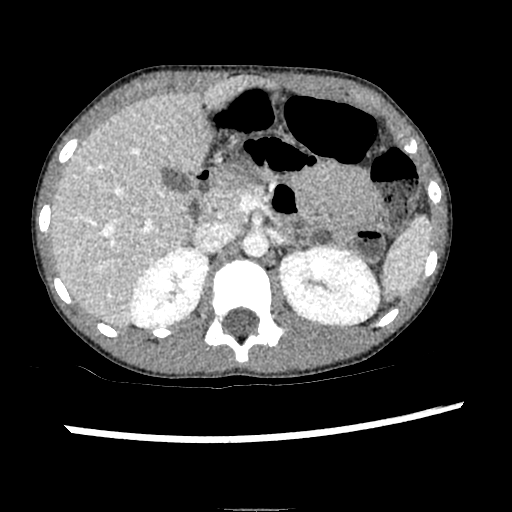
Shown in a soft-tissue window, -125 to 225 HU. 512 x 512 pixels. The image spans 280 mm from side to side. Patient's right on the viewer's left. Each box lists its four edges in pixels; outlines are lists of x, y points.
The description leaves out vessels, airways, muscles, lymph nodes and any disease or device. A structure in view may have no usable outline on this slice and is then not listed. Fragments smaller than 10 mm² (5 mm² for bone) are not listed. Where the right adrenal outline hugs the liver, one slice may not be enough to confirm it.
Transverse CT slice, boy aged 10, IV contrast given.
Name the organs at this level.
Vertebral canal, liver, gallbladder, spleen, stomach, pancreas, duodenum, small bowel, large bowel, right kidney and left kidney.
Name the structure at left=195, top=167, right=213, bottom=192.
Duodenum.
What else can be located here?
- Vertebral canal: left=222, top=307, right=257, bottom=336
- Liver: outline (243, 74) (265, 78) (281, 87) (266, 89) (252, 85) (219, 108) (204, 101) (200, 104) (204, 117) (213, 128) (201, 165) (192, 172) (171, 164) (158, 168) (160, 185) (167, 192) (185, 196) (194, 191) (198, 193) (189, 206) (192, 219) (189, 238) (141, 271) (127, 300) (128, 325) (110, 323) (94, 316) (64, 284) (51, 245) (54, 202) (73, 156) (101, 125) (137, 102) (160, 95) (194, 93)
- Gallbladder: left=160, top=166, right=193, bottom=193
- Spleen: outline (420, 214) (428, 218) (431, 228) (425, 264) (417, 281) (407, 293) (391, 301) (386, 301) (381, 289) (381, 273) (387, 253) (408, 224)
- Stomach: outline (240, 159) (248, 160) (256, 166) (257, 172) (254, 176) (248, 175) (229, 166) (224, 165) (227, 162)
- Pancreas: left=199, top=166, right=264, bottom=222
- Small bowel: outline (267, 132) (288, 136) (316, 158) (365, 170) (386, 216) (385, 249) (379, 262) (370, 264) (352, 250) (334, 244) (312, 245) (291, 253) (285, 251) (284, 239) (276, 230) (276, 219) (268, 206) (269, 196) (277, 182) (274, 179) (260, 181) (258, 166) (249, 158) (225, 161) (223, 158) (226, 141) (234, 146) (236, 134) (253, 136)
- Large bowel: left=208, top=87, right=275, bottom=134; outline (291, 93) (344, 102) (371, 114) (377, 121) (378, 134) (364, 160) (357, 164) (343, 164) (331, 158) (316, 156) (304, 148) (290, 133) (284, 121) (283, 103); outline (391, 145) (397, 146) (412, 159) (419, 173) (421, 189) (413, 215) (396, 235) (389, 238) (387, 237) (386, 208) (369, 177) (369, 169) (372, 160)
- Right kidney: outline (184, 246) (202, 253) (208, 261) (207, 273) (196, 306) (188, 315) (170, 325) (141, 327) (134, 324) (130, 318) (129, 304) (139, 277) (162, 256)
- Left kidney: outline (318, 246) (343, 248) (361, 259) (372, 272) (379, 289) (379, 303) (369, 317) (351, 325) (330, 325) (304, 317) (290, 305) (280, 282) (280, 263) (287, 256)
- Bone: left=39, top=205, right=50, bottom=231; left=54, top=278, right=70, bottom=303; left=59, top=139, right=76, bottom=162; left=97, top=323, right=116, bottom=337; left=153, top=328, right=170, bottom=337; outline (236, 260) (259, 266) (265, 272) (271, 295) (269, 312) (272, 321) (282, 330) (275, 345) (270, 346) (267, 343) (252, 345) (247, 351) (247, 360) (242, 362) (236, 359) (235, 351) (227, 344) (215, 346) (205, 340) (215, 317) (212, 303) (214, 280) (226, 264) with a hole (241, 305) (253, 310) (260, 318) (258, 334) (251, 335) (242, 346) (231, 336) (224, 334) (220, 325) (223, 315) (229, 309); left=377, top=309, right=398, bottom=326; left=405, top=140, right=416, bottom=153; left=425, top=251, right=437, bottom=275; left=428, top=181, right=441, bottom=202
- Body surface (skin): outline (170, 64) (295, 66) (344, 72) (383, 90) (422, 133) (439, 163) (449, 190) (452, 213) (449, 252) (441, 277) (426, 305) (377, 353) (342, 369) (290, 379) (162, 379) (135, 373) (110, 361) (84, 342) (61, 318) (40, 277) (32, 245) (32, 204) (44, 161) (61, 132) (106, 87) (136, 70)